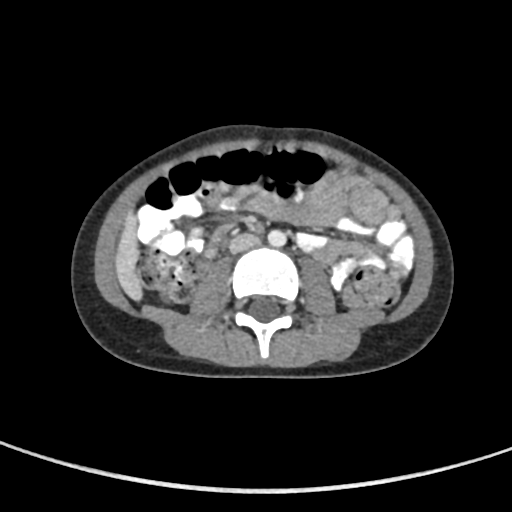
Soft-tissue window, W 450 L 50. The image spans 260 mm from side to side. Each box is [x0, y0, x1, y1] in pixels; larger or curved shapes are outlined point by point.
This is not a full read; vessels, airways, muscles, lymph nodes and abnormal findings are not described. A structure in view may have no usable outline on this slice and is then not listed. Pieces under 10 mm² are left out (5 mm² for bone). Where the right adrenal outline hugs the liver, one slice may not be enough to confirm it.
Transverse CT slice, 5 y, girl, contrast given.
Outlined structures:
[{"structure": "liver", "location": ["outline 129,210 132,211 135,221 137,244 135,267 142,293 141,298 138,300 133,299 125,292 119,281 116,270 116,255 124,223"]},
{"structure": "small intestine", "location": ["outline 338,168 373,182 391,203 400,208 414,246 411,268 402,280 395,280 376,265 365,264 357,267 337,290 331,284 331,270 303,251 294,242 294,233 306,232 345,242 365,240 363,235 337,227 275,222 250,211 211,210 197,217 181,216 173,221 184,234 201,225 206,237 217,225 235,221 236,226 223,236 213,257 200,253 194,247 167,253 140,241 137,215 143,205 168,211 176,206 179,197 191,196 211,183 235,188 257,186 281,200 287,200"]},
{"structure": "large intestine", "location": ["outline 145,248 153,248 170,256 192,249 198,254 207,256 207,265 195,283 192,295 187,302 175,305 167,304 160,298 156,290 148,289 142,283 138,274 137,260 139,252", "outline 262,145 319,152 329,159 330,166 315,183 301,186 284,199 256,184 235,186 221,181 208,181 193,193 178,195 174,205 164,210 152,206 144,198 149,183 178,162 222,150", "outline 368,266 378,268 385,272 400,287 399,297 391,305 384,307 348,307 342,299 344,285 358,269"]},
{"structure": "bones", "location": ["outline 263,248 281,252 291,260 295,267 298,286 297,293 292,300 275,294 258,293 239,298 234,293 231,279 238,261 246,254", "outline 239,312 251,316 260,323 269,323 276,318 289,316 291,318 291,324 286,328 281,327 277,329 271,335 268,344 268,355 264,358 261,355 259,342 253,329 249,326 238,325 236,323 235,317 236,314"]},
{"structure": "skin surface", "location": ["outline 229,124 302,127 333,132 388,161 422,192 443,225 453,261 453,286 447,312 424,347 397,364 355,375 224,378 167,373 133,365 114,356 95,341 78,315 71,283 72,253 86,214 112,182 144,158 196,132"]}]